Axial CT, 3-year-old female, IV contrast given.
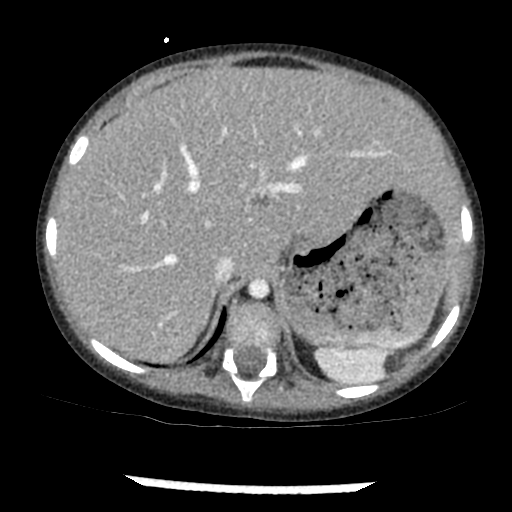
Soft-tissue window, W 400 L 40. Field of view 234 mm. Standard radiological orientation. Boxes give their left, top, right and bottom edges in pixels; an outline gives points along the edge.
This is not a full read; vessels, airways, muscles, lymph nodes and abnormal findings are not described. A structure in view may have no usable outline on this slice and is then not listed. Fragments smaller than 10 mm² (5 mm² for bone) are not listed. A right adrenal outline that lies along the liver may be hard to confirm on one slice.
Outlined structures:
Liver at outline (210, 67) (300, 68) (326, 72) (368, 90) (409, 117) (441, 164) (457, 205) (460, 251) (450, 285) (447, 285) (450, 256) (444, 213) (429, 196) (411, 187) (390, 183) (373, 189) (349, 219) (328, 237) (314, 242) (294, 236) (278, 257) (212, 289) (193, 341) (181, 355) (162, 362) (144, 361) (120, 353) (100, 341) (69, 304) (60, 280) (56, 218) (63, 188) (95, 135) (107, 123) (153, 90) (190, 72); area 145.8 cm². Right adrenal at outline (214, 290) (216, 291) (213, 304) (206, 326) (202, 332) (201, 329) (204, 322) (208, 303) (210, 296). The stomach is at outline (387, 186) (400, 186) (424, 197) (439, 210) (444, 221) (447, 277) (425, 333) (410, 345) (399, 348) (317, 345) (304, 341) (289, 324) (280, 298) (279, 282) (288, 266) (290, 254) (299, 242) (321, 245) (328, 241) (352, 220) (373, 192); area 42.3 cm². The spleen is at outline (321, 347) (384, 348) (387, 350) (383, 363) (385, 377) (366, 384) (348, 384) (336, 381) (329, 377) (316, 361) (314, 352) (317, 348); area 4.8 cm². Bone: left=46, top=218, right=56, bottom=255; left=70, top=137, right=87, bottom=163; outline (92, 340) (99, 342) (126, 361) (141, 368) (143, 371) (132, 372) (114, 365) (96, 351) (92, 344); outline (229, 349) (232, 351) (232, 358) (237, 370) (234, 375) (238, 379) (248, 382) (258, 381) (262, 379) (259, 374) (267, 363) (269, 349) (275, 356) (275, 372) (272, 375) (267, 375) (262, 379) (260, 384) (252, 393) (250, 399) (247, 401) (243, 399) (241, 391) (232, 378) (232, 374) (223, 366) (225, 353); left=337, top=385, right=377, bottom=397; outline (455, 306) (458, 307) (458, 315) (454, 324) (442, 340) (433, 347) (432, 344) (437, 333); left=461, top=207, right=472, bottom=241. Body surface (skin) at outline (248, 42) (322, 48) (367, 62) (401, 79) (423, 96) (439, 115) (465, 162) (477, 193) (483, 221) (483, 271) (477, 301) (466, 329) (450, 355) (426, 380) (394, 401) (362, 414) (324, 421) (274, 422) (219, 417) (154, 403) (120, 387) (88, 365) (61, 333) (44, 295) (36, 257) (40, 201) (56, 155) (81, 116) (108, 89) (154, 60) (193, 48).